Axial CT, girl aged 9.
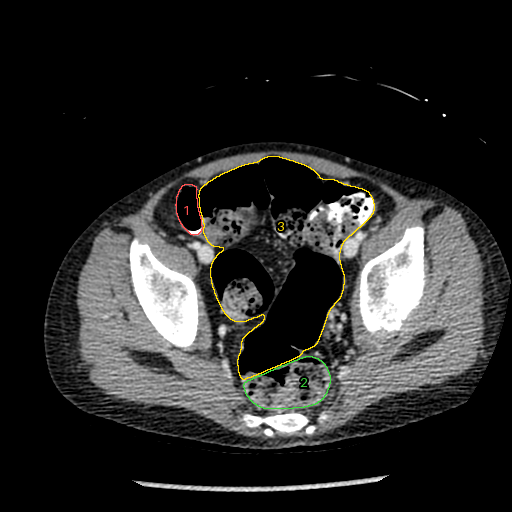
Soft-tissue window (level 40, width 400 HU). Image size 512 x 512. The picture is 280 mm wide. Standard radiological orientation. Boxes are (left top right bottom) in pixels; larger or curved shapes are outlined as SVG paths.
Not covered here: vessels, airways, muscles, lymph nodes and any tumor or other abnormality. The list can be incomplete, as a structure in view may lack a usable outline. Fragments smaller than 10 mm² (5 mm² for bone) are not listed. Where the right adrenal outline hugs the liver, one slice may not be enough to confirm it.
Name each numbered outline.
1: small bowel
2: rectum
3: large bowel
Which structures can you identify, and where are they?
- Small bowel: (175 184 202 235); area 3.1 cm²
- Large bowel: outline M267 156L293 160L310 167L323 179H334L368 191L374 210L341 246L339 259L344 274L343 290L327 315L317 343L289 361L242 379L237 365L242 338L264 316L234 321L222 310L212 287L210 267L223 248L211 245L203 233L198 194L200 188L216 176Z; area 74.2 cm²
- Rectum: outline M305 356L321 360L330 375L327 392L317 403L304 407L263 408L253 403L246 395L243 384L247 380Z; area 10.1 cm²
- Bone: outline M135 240L139 244H146L154 257L167 268L188 277L193 283L197 296L198 322L196 334L189 345L179 346L166 339L145 314L134 289L130 268V247Z; outline M291 413L300 414L305 417L307 421L299 429L290 432L280 431L264 421L255 426H250L244 419L246 415L255 416L263 419L271 416Z; (266 430 273 435); (308 426 313 432); outline M415 227L423 230L422 294L417 305L401 321L399 329L389 331L382 327L372 332L363 322L360 311L361 273L370 260L399 242L408 228Z
- Body surface (skin): outline M252 143L315 146L421 180L457 198L484 222L510 267V298L490 357L463 402L438 415L374 435L314 447L257 451L132 429L82 411L58 390L46 361L44 320L52 283L75 240L108 207L154 178L204 154Z